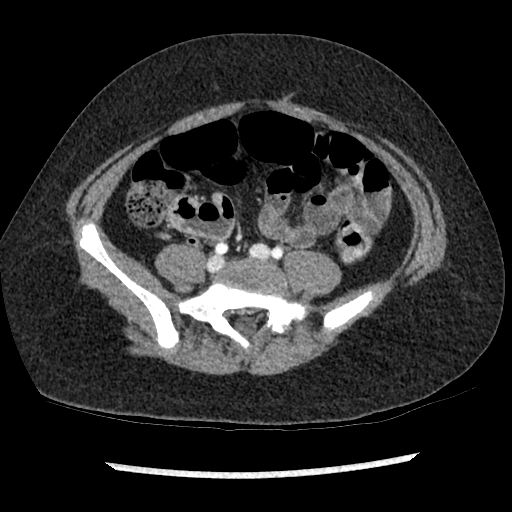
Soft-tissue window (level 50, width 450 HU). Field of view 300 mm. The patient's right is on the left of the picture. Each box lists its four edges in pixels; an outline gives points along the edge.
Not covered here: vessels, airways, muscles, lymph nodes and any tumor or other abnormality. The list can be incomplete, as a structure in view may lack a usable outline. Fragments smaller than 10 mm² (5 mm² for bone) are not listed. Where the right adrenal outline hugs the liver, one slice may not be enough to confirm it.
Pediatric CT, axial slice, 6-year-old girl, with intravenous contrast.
On this slice:
- Large intestine: outline (265, 109) (285, 112) (312, 125) (315, 140) (310, 151) (288, 166) (251, 163) (245, 180) (229, 187) (215, 185) (196, 172) (186, 171) (190, 178) (188, 188) (173, 199) (158, 226) (140, 227) (130, 220) (125, 208) (130, 172) (135, 159) (143, 151) (150, 148) (159, 151) (160, 141) (169, 134); left=185, top=236, right=201, bottom=247; outline (345, 218) (358, 229) (370, 236) (374, 241) (373, 248) (366, 258) (359, 263) (348, 266) (342, 263) (340, 255) (334, 245) (334, 235) (336, 230) (341, 221)
- Small intestine: outline (218, 190) (230, 197) (235, 209) (233, 230) (226, 240) (218, 241) (185, 233) (175, 228) (168, 221) (168, 215) (178, 196) (188, 193) (196, 200) (207, 201) (210, 198) (210, 194); outline (321, 128) (355, 136) (381, 159) (391, 176) (391, 212) (376, 235) (343, 217) (334, 230) (319, 242) (304, 248) (292, 247) (257, 230) (257, 217) (264, 201) (265, 177) (278, 168) (290, 168) (307, 156) (315, 148) (317, 132)
- Bones: outline (90, 223) (95, 226) (107, 255) (116, 267) (132, 281) (155, 295) (168, 309) (171, 322) (178, 335) (178, 340) (172, 347) (165, 348) (158, 343) (155, 324) (145, 304) (116, 275) (80, 245) (82, 236) (81, 229); outline (215, 286) (227, 286) (246, 292) (274, 295) (288, 303) (301, 305) (304, 308) (304, 313) (300, 319) (293, 318) (287, 325) (283, 325) (283, 330) (278, 332) (267, 325) (269, 311) (264, 307) (245, 306) (224, 310) (221, 315) (247, 341) (248, 345) (244, 347) (229, 335) (217, 331) (208, 321) (196, 319) (189, 313) (180, 311) (179, 304) (181, 302) (197, 297); outline (368, 291) (371, 292) (372, 298) (361, 311) (351, 317) (346, 322) (332, 329) (329, 329) (324, 325) (324, 318) (328, 312) (355, 299)
- Skin surface: outline (228, 33) (298, 34) (354, 48) (399, 76) (430, 107) (457, 146) (495, 227) (503, 259) (505, 291) (501, 316) (487, 347) (461, 375) (433, 395) (405, 407) (352, 421) (256, 426) (168, 421) (72, 409) (48, 399) (30, 375) (1, 298) (1, 232) (67, 129) (113, 79) (164, 48) (194, 38)